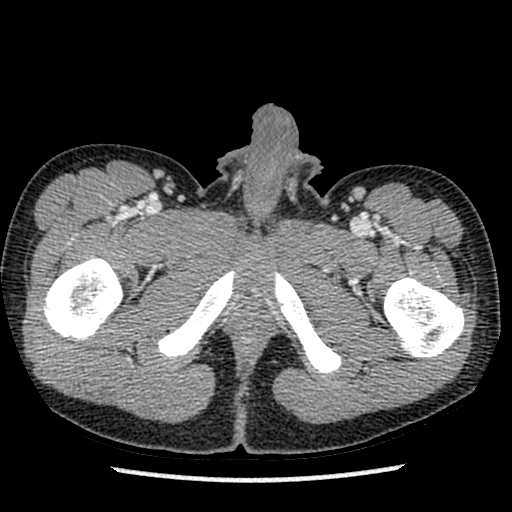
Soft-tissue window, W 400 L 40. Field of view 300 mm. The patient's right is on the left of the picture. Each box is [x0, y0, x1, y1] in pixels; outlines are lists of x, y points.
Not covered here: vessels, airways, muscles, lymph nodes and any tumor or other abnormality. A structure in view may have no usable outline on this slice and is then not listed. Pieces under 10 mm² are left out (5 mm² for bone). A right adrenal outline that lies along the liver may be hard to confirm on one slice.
Pediatric CT, axial slice, 12-year-old male, with intravenous and oral contrast.
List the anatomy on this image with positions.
| Organ or tissue | Where |
|---|---|
| Upper right femur | outline 98,258 104,260 110,267 123,295 89,336 74,338 64,335 54,328 47,317 46,297 62,275 |
| Upper left femur | outline 403,278 409,278 441,294 451,301 461,314 463,324 460,332 452,343 437,355 419,357 408,352 384,313 383,303 386,293 392,284 |
| Remaining bones | outline 232,271 234,273 230,296 221,311 192,348 176,356 168,356 160,351 158,342 183,325 214,282; outline 277,273 293,288 300,299 308,320 317,336 340,357 340,364 335,370 321,372 315,368 309,360 297,333 281,310 283,304 278,300 275,293 275,278 |
| Body surface (skin) | outline 267,105 278,106 293,118 302,147 318,164 317,184 321,188 327,188 364,168 408,164 442,174 470,200 489,239 499,290 499,331 478,381 462,399 417,423 352,447 302,455 231,452 193,456 152,451 104,439 67,421 51,408 34,383 16,344 1,298 1,242 27,183 57,154 96,143 130,145 158,152 178,162 199,180 207,181 214,176 220,160 248,139 255,114 |